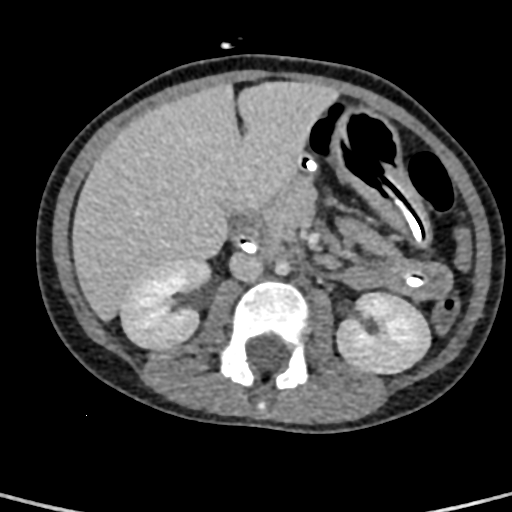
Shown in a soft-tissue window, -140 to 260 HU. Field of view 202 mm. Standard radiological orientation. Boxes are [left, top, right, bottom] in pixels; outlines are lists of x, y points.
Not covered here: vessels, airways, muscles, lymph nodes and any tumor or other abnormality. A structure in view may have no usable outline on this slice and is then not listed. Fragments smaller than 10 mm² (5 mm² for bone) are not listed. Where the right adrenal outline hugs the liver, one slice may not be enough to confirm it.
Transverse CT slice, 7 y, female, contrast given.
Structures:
Liver at outline 270,82 320,84 337,92 335,99 308,128 291,175 263,205 250,209 227,207 224,210 227,233 216,252 207,257 174,257 147,266 124,288 115,315 109,320 102,319 82,291 72,254 78,200 97,160 125,129 147,114 178,99 225,84 233,87 235,122 238,133 244,137 247,132 238,108 240,93 250,86; area 51.1 cm². The stomach is at outline 354,107 371,110 394,126 401,165 429,219 431,239 426,248 415,246 383,220 340,172 334,156 334,138 342,117; area 11.3 cm². Pancreas at [264, 178, 317, 240]; area 3.4 cm². The duodenum is at [232, 234, 258, 254]; [295, 152, 318, 178]; area 1.4 cm². Small bowel: outline 259,213 266,228 282,244 299,245 306,258 322,270 342,270 368,260 386,259 382,255 367,253 358,243 341,234 335,218 344,215 373,229 409,258 444,264 451,271 452,286 438,297 417,299 388,287 355,289 342,281 318,276 291,259 266,258 254,230; area 9.7 cm². Large bowel: outline 339,99 343,100 346,103 347,107 341,115 333,132 332,162 330,163 316,154 310,148 308,143 308,135 315,121 335,101; [407, 148, 455, 214]; [430, 294, 459, 336]; [452, 225, 472, 273]; area 8.1 cm². Right kidney at outline 177,259 198,259 209,267 206,281 190,290 175,291 171,295 175,302 170,310 194,310 198,314 198,324 180,343 155,348 138,345 127,336 121,323 120,305 124,293 129,284 146,269; area 8.6 cm². Left kidney at outline 372,292 390,294 410,303 421,314 429,329 430,339 426,351 413,364 399,371 381,373 362,369 348,362 338,349 337,333 345,319 354,319 369,334 375,334 379,330 372,319 363,316 355,308 359,298; area 8.5 cm². Bone at outline 265,282 291,286 306,305 305,325 299,332 298,341 302,346 307,376 303,383 291,388 279,388 276,378 289,367 296,345 272,330 251,336 244,343 245,361 253,376 249,385 233,381 222,373 222,353 232,338 236,308 246,293. Body surface (skin): outline 236,52 325,60 360,68 392,82 435,118 467,153 485,179 510,239 510,274 491,330 475,360 452,387 428,405 392,421 341,433 292,433 204,423 155,409 107,385 68,350 57,334 38,283 34,240 42,195 58,159 93,118 133,88 177,66.